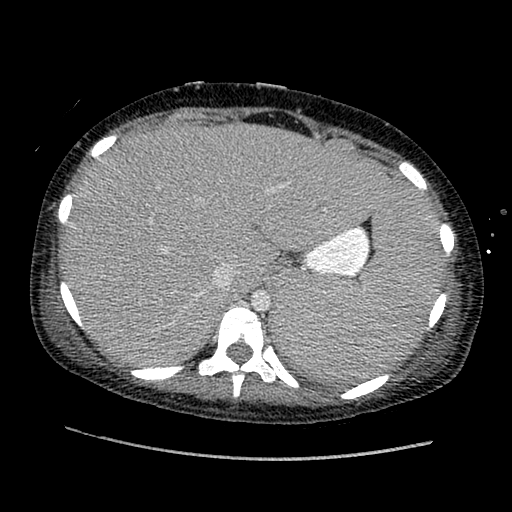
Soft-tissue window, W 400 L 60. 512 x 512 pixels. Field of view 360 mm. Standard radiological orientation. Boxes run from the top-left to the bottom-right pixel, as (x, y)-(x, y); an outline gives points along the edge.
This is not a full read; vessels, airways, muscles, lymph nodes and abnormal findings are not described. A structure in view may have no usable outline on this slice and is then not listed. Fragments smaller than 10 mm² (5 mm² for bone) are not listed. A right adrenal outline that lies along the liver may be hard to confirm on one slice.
Pediatric CT, axial slice, 12 y, girl, IV and oral contrast given.
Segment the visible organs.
- Vertebral canal: (226, 341)-(253, 363)
- Esophagus: (274, 258)-(289, 271)
- Liver: outline (210, 122) (245, 123) (293, 132) (336, 152) (362, 156) (379, 163) (393, 178) (397, 193) (391, 235) (386, 245) (377, 250) (373, 244) (371, 224) (360, 221) (309, 249) (284, 252) (274, 259) (271, 269) (245, 297) (224, 311) (208, 340) (194, 353) (166, 366) (141, 366) (123, 361) (108, 352) (89, 331) (64, 276) (64, 238) (76, 192) (97, 160) (119, 143) (160, 128)
- Spleen: outline (402, 178) (408, 179) (424, 196) (439, 226) (442, 275) (429, 315) (409, 347) (385, 370) (356, 382) (330, 383) (315, 379) (290, 363) (271, 336) (268, 315) (274, 300) (272, 278) (278, 272) (288, 271) (350, 278) (360, 274) (372, 258) (384, 251) (392, 237) (399, 206) (397, 183)
- Stomach: (300, 226)-(369, 276)
- Bone: (58, 195)-(72, 222); outline (63, 282) (68, 288) (73, 303) (80, 317) (81, 325) (76, 322) (65, 306) (60, 291) (60, 286); outline (110, 136) (115, 137) (114, 142) (105, 151) (96, 157) (93, 156) (91, 151) (94, 146) (99, 141); (132, 366)-(181, 380); outline (235, 307) (247, 308) (256, 315) (263, 336) (261, 352) (263, 353) (270, 346) (284, 369) (297, 382) (297, 387) (288, 385) (277, 375) (273, 380) (265, 381) (256, 371) (247, 372) (238, 369) (233, 372) (221, 370) (210, 375) (199, 373) (200, 364) (210, 359) (217, 349) (219, 328) (224, 314) with a hole (237, 337) (245, 338) (251, 344) (255, 354) (254, 360) (242, 368) (234, 367) (224, 356) (227, 347); (232, 374)-(244, 396); outline (383, 375) (387, 375) (388, 377) (376, 389) (355, 398) (346, 399) (341, 396) (342, 394) (344, 394) (348, 390) (354, 388) (359, 384); outline (404, 162) (415, 169) (422, 177) (426, 185) (424, 189) (419, 188) (401, 171) (400, 165); outline (441, 294) (444, 294) (446, 298) (443, 310) (436, 322) (432, 326) (430, 326) (430, 313) (435, 301); (440, 224)-(454, 253)
- Body surface (skin): outline (190, 82) (268, 83) (323, 96) (388, 122) (434, 161) (467, 211) (481, 250) (483, 269) (483, 302) (479, 321) (467, 357) (448, 383) (417, 399) (347, 419) (304, 425) (264, 425) (205, 419) (138, 403) (78, 377) (49, 355) (32, 320) (30, 268) (40, 208) (56, 169) (75, 143) (105, 117) (140, 98)